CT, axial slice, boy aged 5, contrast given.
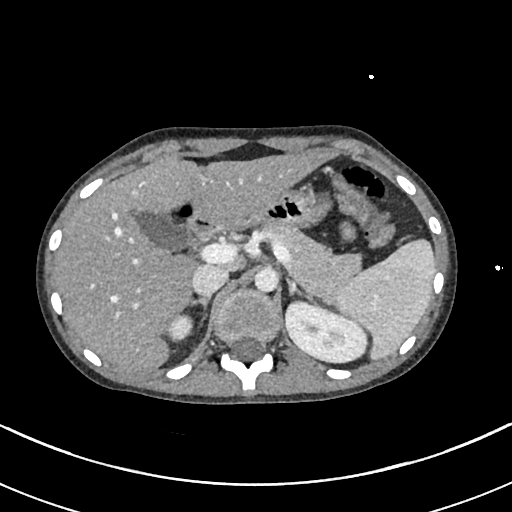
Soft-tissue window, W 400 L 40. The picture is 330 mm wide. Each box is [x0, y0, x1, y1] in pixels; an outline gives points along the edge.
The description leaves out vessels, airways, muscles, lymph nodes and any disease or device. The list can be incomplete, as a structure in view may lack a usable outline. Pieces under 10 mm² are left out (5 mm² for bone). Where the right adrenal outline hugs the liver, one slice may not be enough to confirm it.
Structures:
Liver: outline 310,152 335,152 337,155 243,218 216,222 198,213 188,200 168,210 138,207 131,213 135,231 148,244 172,256 187,255 199,264 191,275 191,296 187,304 171,318 161,335 168,350 167,358 161,364 151,367 123,365 98,354 83,340 64,303 56,269 66,224 82,202 115,180 165,160 186,160 205,167 212,162 249,161; 104.8 cm²
Gallbladder: [133, 209, 190, 250]; 6.7 cm²
Right kidney: [169, 314, 193, 339]; 2.1 cm²
Large intestine: [177, 203, 193, 219]; outline 335,173 349,186 367,196 380,211 389,212 388,221 393,223 396,229 388,242 379,247 369,247 368,241 359,223 351,215 340,211 339,204 334,194 335,189 330,181; 9.6 cm²
Right adrenal gland: outline 202,297 207,300 206,316 203,319 201,326 198,327 203,314 204,305 202,303 198,303 190,306 189,302 200,299
Duodenum: outline 196,216 217,224 221,224 223,227 213,233 208,239 201,241 195,235 191,228 191,221; 2.1 cm²
Stomach: outline 287,191 326,193 331,199 329,209 320,220 310,226 263,222 242,229 228,229 225,227 226,224 238,222 249,217 272,199; 9.7 cm²
Spinal canal: [231, 339, 262, 360]
Pancreas: outline 266,224 294,228 334,255 360,253 361,269 337,290 332,303 328,304 304,289 291,276 286,267 291,258 290,254 262,233 261,228; 15.4 cm²
Left kidney: outline 292,302 311,304 356,323 366,335 366,347 363,353 350,361 331,362 316,358 302,350 290,337 285,324 286,310; 14.7 cm²
Left adrenal gland: outline 286,277 288,277 299,290 307,294 311,298 311,301 296,292 290,295 290,286 286,280
Spleen: outline 420,239 429,243 434,259 427,304 404,340 387,355 373,359 370,356 371,334 342,313 334,298 358,274 406,244; 28.8 cm²
Small intestine: [338, 220, 356, 242]; outline 349,164 354,164 365,168 379,176 386,185 387,192 385,197 382,200 375,199 365,193 360,187 349,183 340,172 340,169 343,166; 5.5 cm²
Bones: [49, 230, 61, 249]; [51, 293, 61, 313]; [80, 179, 101, 198]; [83, 349, 100, 365]; [167, 364, 191, 379]; outline 224,354 226,354 231,360 241,362 248,369 254,362 262,359 266,354 269,354 272,358 272,366 268,371 260,372 256,376 253,389 245,390 242,387 242,381 239,377 232,371 227,370 222,366 221,359; [327, 369, 350, 379]; [397, 176, 415, 194]; [400, 336, 415, 353]; [429, 217, 440, 233]; [433, 273, 443, 293]
Skin surface: outline 320,124 356,128 374,138 429,187 449,220 457,256 453,304 438,338 417,363 390,381 342,397 292,403 226,405 171,401 112,389 94,382 71,363 54,341 42,315 36,288 36,260 44,228 53,210 83,174 134,138 161,128 273,128